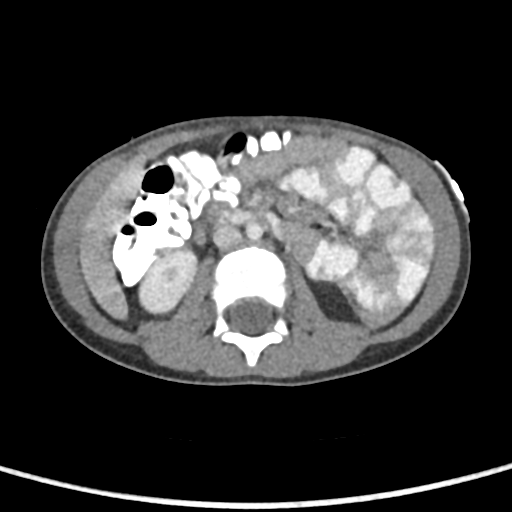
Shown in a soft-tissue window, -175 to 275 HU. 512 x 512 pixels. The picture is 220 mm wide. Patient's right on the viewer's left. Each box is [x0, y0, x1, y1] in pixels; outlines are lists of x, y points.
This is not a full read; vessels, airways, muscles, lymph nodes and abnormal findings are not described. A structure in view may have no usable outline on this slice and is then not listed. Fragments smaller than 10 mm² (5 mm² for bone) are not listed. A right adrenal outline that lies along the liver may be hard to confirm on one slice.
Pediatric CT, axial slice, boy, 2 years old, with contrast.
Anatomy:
Liver at outline 147,149 156,149 157,153 143,163 142,176 127,216 114,233 110,245 113,272 127,304 127,316 120,319 110,314 88,287 80,262 80,233 107,186 133,158; 9.4 cm². The large intestine is at outline 169,154 178,158 186,170 183,204 189,218 190,240 184,249 157,258 138,282 127,286 114,264 112,243 130,215 146,165; [247, 129, 292, 157]; [356, 307, 403, 328]; 14.3 cm². The right kidney is at [139, 251, 196, 312]; 4.5 cm². The small intestine is at outline 235,131 247,132 245,150 251,159 263,153 284,151 295,134 343,138 370,149 408,184 435,230 433,259 418,293 405,305 379,315 353,305 336,282 312,279 293,255 292,247 285,242 283,220 306,224 326,239 345,240 359,250 370,245 312,202 286,193 270,182 243,190 237,207 231,211 220,211 215,217 207,230 206,245 194,244 191,218 184,202 189,175 179,154 195,149 213,156 218,141; 44.9 cm². Duodenum at outline 237,209 269,211 274,213 279,219 283,228 283,239 280,241 275,236 271,225 263,220 249,219 240,224 230,224 218,220 218,217 227,218 234,210; 1.5 cm². Bones at outline 252,246 273,253 283,265 283,303 278,307 256,295 240,297 221,311 221,317 229,332 252,338 274,331 279,320 283,321 287,333 279,342 270,343 262,349 255,364 251,366 245,353 236,344 224,341 221,333 214,335 218,311 213,291 217,283 216,268 223,257. The skin surface is at outline 262,114 315,116 356,124 405,142 446,170 463,197 470,233 467,283 451,318 431,339 394,361 345,377 293,386 200,385 169,381 114,363 86,347 60,322 42,283 44,233 50,215 66,188 96,159 151,130 195,118.